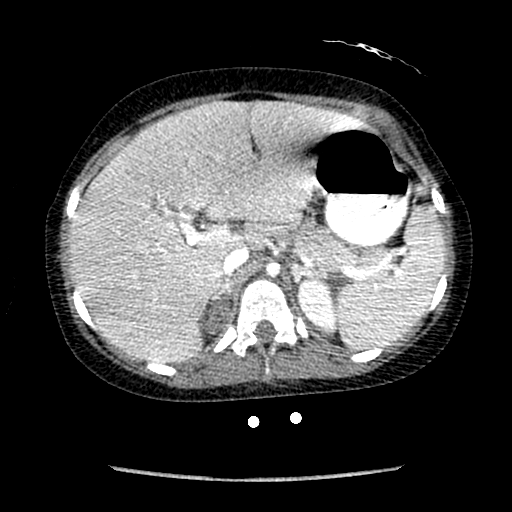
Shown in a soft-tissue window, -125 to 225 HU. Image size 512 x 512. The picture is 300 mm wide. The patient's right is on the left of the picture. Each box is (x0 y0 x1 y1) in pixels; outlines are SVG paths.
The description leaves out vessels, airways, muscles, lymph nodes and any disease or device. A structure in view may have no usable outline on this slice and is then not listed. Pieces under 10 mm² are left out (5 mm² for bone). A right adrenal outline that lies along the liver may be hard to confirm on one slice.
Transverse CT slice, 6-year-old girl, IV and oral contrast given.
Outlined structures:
- Spinal canal: (255 321 275 342)
- Liver: outline M215 102H275L306 106L357 119L368 128L347 126L331 129L308 145L303 158L315 192L303 206L285 241L255 250L219 279L199 316L198 333L202 345L197 353L180 361L156 362L119 345L94 318L76 268L74 219L82 196L94 177L129 141L172 114Z
- Spleen: outline M427 203L437 210L446 245L443 271L429 301L418 318L394 339L365 349L348 347L338 326L337 292L348 284L391 273L404 255V232L410 214L417 206Z; (414 184 427 196)
- Stomach: outline M345 129L367 130L379 136L411 184V198L404 222L396 236L382 245L359 246L344 241L332 232L324 218L327 193L312 169L309 153L324 136Z
- Pancreas: outline M313 229H320L331 234L357 252H363L370 248H384L387 250V253L384 258L374 266H346L337 270H323L318 268L307 258L300 246L302 235Z
- Right adrenal gland: (216 282 232 295)
- Left adrenal gland: (290 264 321 283)
- Left kidney: (298 280 336 335)
- Skeleton: (67 189 79 217); outline M80 287V297L89 314L90 320L93 324L92 326L80 316L74 304L73 295Z; (148 362 174 375); outline M258 280L271 282L280 289L293 316L292 321L295 325L298 319H301L307 332L306 336H302L294 326L296 338L294 342H279L275 337L280 329V324L277 321L262 318L250 323L249 328L256 337V341L245 348L243 355L234 351L232 341L222 350L215 351L216 345L228 328H237L246 289Z; (352 348 380 362); (430 276 446 308); (432 189 444 211)
- Outer skin contour: outline M235 66L318 70L372 84L394 97L412 115L447 170L465 204L471 225V279L463 312L451 338L429 363L416 372L391 383L350 391L181 403L135 395L107 383L86 368L66 343L48 289L44 235L48 210L76 152L103 115L140 86L181 72Z